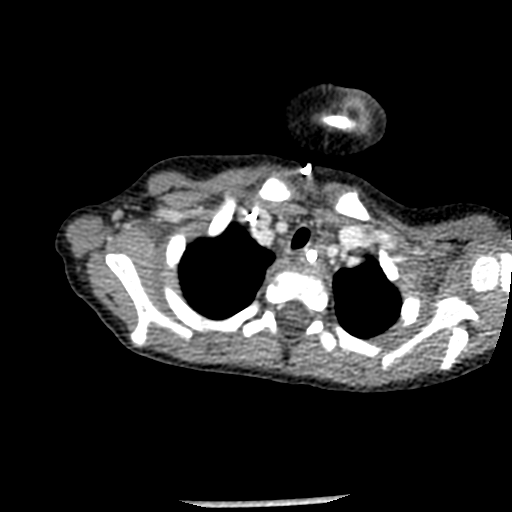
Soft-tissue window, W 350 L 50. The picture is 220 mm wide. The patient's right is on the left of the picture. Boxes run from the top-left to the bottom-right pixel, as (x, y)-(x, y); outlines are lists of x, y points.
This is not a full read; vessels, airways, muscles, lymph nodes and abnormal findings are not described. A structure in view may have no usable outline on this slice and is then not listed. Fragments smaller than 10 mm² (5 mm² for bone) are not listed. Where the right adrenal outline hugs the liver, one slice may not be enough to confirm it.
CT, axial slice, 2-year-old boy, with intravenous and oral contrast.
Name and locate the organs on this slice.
| Structure | Location |
|---|---|
| Vertebral canal | (276, 299)-(311, 337) |
| Right lung | outline (231, 226) (240, 228) (273, 258) (265, 267) (253, 298) (244, 307) (226, 317) (209, 317) (199, 311) (186, 296) (180, 279) (180, 265) (191, 245) (214, 240) |
| Left lung | outline (371, 260) (378, 265) (397, 292) (400, 303) (399, 313) (383, 330) (368, 337) (359, 337) (346, 330) (338, 318) (334, 277) (342, 269) (351, 270) |
| Esophagus | (301, 247)-(325, 267) |
| Bone | outline (108, 254) (123, 254) (130, 259) (140, 281) (140, 285) (151, 304) (172, 322) (188, 329) (191, 332) (191, 335) (188, 338) (182, 336) (170, 327) (151, 320) (146, 326) (145, 339) (143, 342) (139, 344) (132, 339) (131, 335) (138, 325) (138, 313) (134, 301) (121, 280) (106, 263) (106, 256); outline (166, 288) (169, 288) (173, 291) (203, 321) (206, 320) (211, 322) (223, 322) (253, 305) (255, 305) (257, 309) (252, 316) (245, 319) (235, 330) (223, 331) (220, 329) (210, 328) (203, 328) (199, 330) (186, 324) (176, 315) (170, 307) (166, 298); (166, 235)-(185, 266); (209, 200)-(234, 234); (243, 311)-(275, 336); (259, 178)-(289, 201); (266, 272)-(327, 311); (306, 320)-(322, 334); (321, 332)-(335, 350); (324, 116)-(352, 128); (336, 192)-(368, 220); outline (337, 327) (339, 327) (350, 336) (378, 348) (378, 351) (371, 356) (343, 348) (340, 345) (340, 338) (336, 330); (379, 250)-(398, 280); outline (452, 297) (457, 298) (471, 307) (477, 315) (477, 319) (474, 320) (471, 318) (463, 318) (455, 325) (450, 327) (442, 327) (432, 332) (413, 345) (408, 351) (398, 357) (395, 357) (388, 365) (384, 367) (382, 363) (384, 356) (397, 350) (419, 334) (436, 315) (436, 311) (438, 309) (437, 304) (442, 300); (402, 297)-(419, 325); outline (455, 327) (460, 328) (467, 333) (467, 341) (464, 347) (454, 358) (449, 367) (443, 368) (441, 366) (443, 363) (443, 359) (446, 356) (446, 351) (448, 349) (450, 337) (453, 334) (452, 329); (471, 253)-(511, 291) |
| Body surface (skin) | outline (321, 84) (337, 84) (363, 91) (383, 110) (385, 126) (381, 136) (350, 162) (351, 167) (366, 180) (408, 204) (478, 204) (510, 219) (510, 306) (489, 356) (472, 371) (436, 385) (362, 393) (187, 369) (147, 358) (129, 349) (72, 288) (57, 247) (63, 223) (75, 211) (115, 194) (153, 165) (172, 157) (291, 150) (294, 145) (286, 123) (287, 108) (299, 93) |